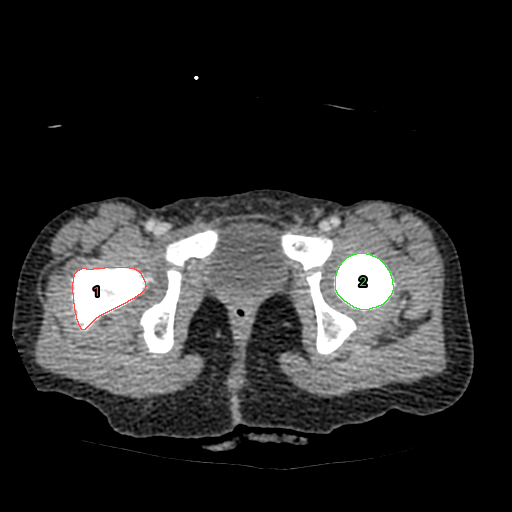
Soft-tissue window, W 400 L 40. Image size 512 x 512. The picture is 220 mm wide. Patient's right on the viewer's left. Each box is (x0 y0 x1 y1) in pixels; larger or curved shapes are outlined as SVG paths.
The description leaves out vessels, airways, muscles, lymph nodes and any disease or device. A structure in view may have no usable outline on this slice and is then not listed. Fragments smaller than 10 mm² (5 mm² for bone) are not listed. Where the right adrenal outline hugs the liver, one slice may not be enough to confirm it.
Transverse CT slice, 4-year-old girl, IV and oral contrast given.
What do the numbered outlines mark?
1: right proximal femur
2: left femoral head
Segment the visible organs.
Right proximal femur: outline M104 267H129L138 270L145 281V289L134 298L100 315L85 329H81L76 319L73 303L72 282L74 273L81 268Z
Urinary bladder: outline M245 223L267 226L276 231L286 260L287 273L284 283L268 289L218 290L208 287L205 283L206 266L220 239L221 231L228 226Z
Rectum: (230 301 256 348)
Left femoral head: outline M356 253H366L379 258L389 270L393 290L383 304L369 309H359L344 301L337 294L335 290L336 271L346 257Z
Other bones: outline M169 270H175L181 276L179 294L173 316V344L166 352H152L149 350L144 339V329L140 322L145 311L155 304H158L166 295L168 289L167 273Z; outline M208 230L214 232L217 238L213 249L206 256L202 258L191 256L185 259L182 265H176L166 258L168 247L171 244Z; (282 234 332 270); outline M316 272H320L321 275L319 280V290L323 300L331 308L350 318L356 327L338 347L327 354L320 353L317 350L316 341L318 323L310 292V285L306 279L308 276Z
Outer skin contour: outline M266 189L338 202H396L424 212L443 228L459 260L473 344L469 381L453 403L426 414L388 413L308 439L250 438L216 447L177 438L123 434L91 406L49 391L34 380L16 343L13 309L24 259L36 237L52 219L72 207L109 198L160 205L192 197Z